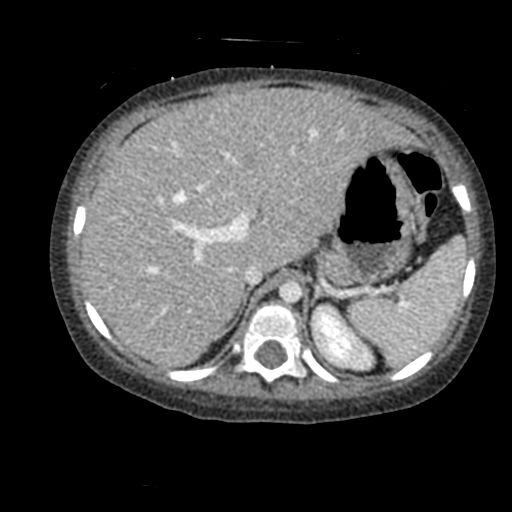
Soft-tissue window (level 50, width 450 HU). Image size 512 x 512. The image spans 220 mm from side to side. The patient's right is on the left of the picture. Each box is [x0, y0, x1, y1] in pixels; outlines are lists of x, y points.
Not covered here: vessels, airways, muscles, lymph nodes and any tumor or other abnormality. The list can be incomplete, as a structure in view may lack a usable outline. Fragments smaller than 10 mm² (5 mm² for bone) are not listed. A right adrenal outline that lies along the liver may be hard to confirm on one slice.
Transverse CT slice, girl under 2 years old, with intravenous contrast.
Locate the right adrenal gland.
Outline 247,291 249,291 249,294 243,311 237,322 229,331 217,340 213,340 215,334 220,329 227,327 232,322 241,308 243,302 243,295.
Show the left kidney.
Outline 321,302 333,304 350,328 370,350 376,360 376,364 372,369 357,370 337,367 321,354 311,332 312,311; about 5.0 cm² on this slice.
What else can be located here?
Liver: outline 269,89 309,90 353,102 403,128 425,147 389,145 360,155 344,173 325,228 316,242 304,252 264,272 258,282 246,282 231,318 213,334 194,359 177,366 153,362 119,338 88,289 82,265 82,244 86,214 94,190 124,143 146,124 176,110 223,96; about 97.4 cm² on this slice
Spinal canal: [257, 340, 286, 369]
Left adrenal gland: outline 306,277 310,277 316,284 319,285 325,293 336,298 338,301 334,301 330,297 320,296 316,300 315,304 310,306 314,289 309,282 303,281
Pancreas: [324, 250, 361, 285]; about 1.8 cm² on this slice
Stomach: outline 378,151 382,151 387,160 398,168 409,186 415,229 403,267 387,279 372,281 355,260 332,247 331,242 336,224 335,203 344,178 360,158; about 14.6 cm² on this slice
Spleen: outline 458,234 465,241 465,263 449,322 426,350 401,367 389,365 379,347 349,321 346,314 348,305 376,299 399,302 411,297 432,255; about 13.4 cm² on this slice
Large intestine: outline 396,147 427,152 436,158 443,169 445,187 438,194 439,206 427,226 427,239 418,244 414,243 418,225 414,213 415,197 412,186 405,172 386,155 388,150; about 4.9 cm² on this slice
Skeleton: [74, 206, 85, 234]; outline 86,302 88,302 95,309 106,327 110,337 108,338 105,336 94,325 88,314; [169, 368, 214, 381]; outline 270,305 278,305 287,309 295,321 294,327 296,331 294,336 298,339 300,345 294,361 300,373 302,369 305,371 303,375 283,373 268,381 257,371 248,371 240,368 244,364 244,339 252,319 258,310 with a hole 266,339 278,340 286,349 288,356 283,364 272,370 262,366 253,357 258,346; outline 307,349 309,350 315,361 330,374 336,380 335,381 325,380 320,377 310,367 302,356 304,351; [392, 352, 431, 379]; [453, 185, 470, 210]; [463, 260, 474, 296]
Outer skin contour: outline 230,66 318,69 366,76 392,84 438,112 469,151 485,185 493,217 493,296 481,333 467,360 452,380 428,399 397,411 324,423 215,421 161,407 114,385 94,371 78,352 58,308 49,267 54,207 74,155 111,111 140,90 185,74